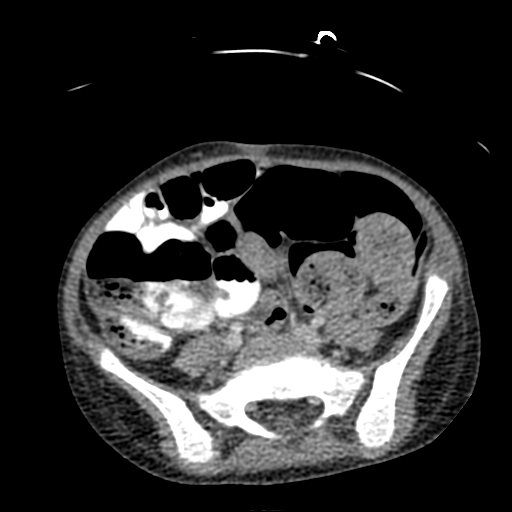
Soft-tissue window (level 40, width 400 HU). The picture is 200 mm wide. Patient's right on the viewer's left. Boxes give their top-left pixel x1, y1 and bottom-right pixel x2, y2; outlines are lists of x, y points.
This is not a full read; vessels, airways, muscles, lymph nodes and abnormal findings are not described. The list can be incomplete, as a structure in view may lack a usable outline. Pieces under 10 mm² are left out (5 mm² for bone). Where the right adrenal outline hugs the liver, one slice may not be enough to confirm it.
CT, axial slice, female, 3 years old, IV and oral contrast given.
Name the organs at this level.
Small intestine and large intestine.
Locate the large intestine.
Outline [112, 233, 131, 236, 145, 253, 170, 242, 189, 242, 203, 248, 208, 256, 215, 312, 213, 320, 199, 331, 177, 337, 153, 359, 132, 360, 114, 351, 100, 331, 84, 283, 94, 243]; outline [375, 218, 396, 223, 413, 245, 424, 245, 417, 291, 395, 323, 374, 328, 351, 314, 332, 323, 320, 324, 292, 311, 273, 333, 265, 333, 254, 325, 252, 312, 263, 297, 264, 283, 248, 252, 248, 243, 271, 252, 288, 246, 342, 244, 354, 238, 367, 222]; 39.9 cm².
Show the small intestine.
Outline [235, 159, 289, 161, 376, 172, 401, 187, 418, 204, 428, 220, 427, 230, 415, 244, 395, 219, 375, 215, 364, 221, 349, 238, 336, 242, 293, 241, 273, 249, 246, 235, 239, 242, 239, 249, 260, 280, 260, 293, 254, 303, 239, 314, 220, 319, 212, 305, 213, 258, 201, 240, 174, 236, 146, 250, 137, 234, 123, 230, 107, 231, 105, 225, 123, 206, 160, 182, 188, 170]; 35.2 cm².
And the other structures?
Bones: outline [104, 350, 108, 350, 128, 371, 137, 377, 176, 396, 184, 403, 194, 421, 211, 439, 209, 450, 212, 454, 209, 458, 202, 461, 189, 461, 186, 457, 181, 456, 176, 438, 167, 422, 167, 418, 160, 409, 133, 385, 102, 366, 101, 360]; outline [298, 356, 322, 361, 321, 366, 327, 363, 342, 372, 361, 374, 364, 381, 342, 414, 325, 416, 324, 401, 313, 394, 249, 401, 244, 406, 244, 413, 273, 434, 272, 437, 265, 437, 239, 425, 227, 425, 201, 407, 201, 394, 211, 395, 219, 391, 237, 374, 254, 366, 268, 366]; x1=314 y1=420 x2=322 y2=426; outline [431, 276, 436, 276, 445, 282, 446, 292, 401, 372, 394, 401, 394, 427, 390, 437, 377, 446, 367, 445, 361, 440, 356, 429, 357, 420, 371, 394, 377, 369, 398, 355, 413, 337, 422, 315, 426, 286]
Skin surface: outline [206, 142, 307, 144, 355, 152, 379, 162, 418, 186, 446, 213, 465, 252, 479, 320, 481, 351, 471, 392, 453, 418, 428, 443, 388, 461, 315, 479, 277, 485, 192, 485, 163, 479, 137, 467, 117, 453, 86, 420, 68, 384, 58, 333, 58, 286, 68, 255, 88, 221, 115, 192, 175, 152]